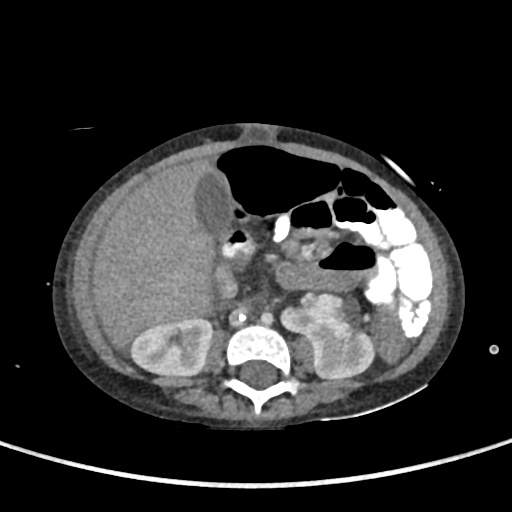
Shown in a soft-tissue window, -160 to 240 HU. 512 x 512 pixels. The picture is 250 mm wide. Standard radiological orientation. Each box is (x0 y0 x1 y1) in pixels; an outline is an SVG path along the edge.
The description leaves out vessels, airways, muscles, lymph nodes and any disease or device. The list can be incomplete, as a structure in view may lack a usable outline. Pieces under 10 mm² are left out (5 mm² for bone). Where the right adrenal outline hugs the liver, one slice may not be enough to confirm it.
Axial CT, 2 y, male, contrast given.
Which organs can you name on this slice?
Liver, gallbladder, small intestine, large intestine, right kidney and left kidney.
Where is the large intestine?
Outline M250 144H270L340 164L366 174L369 182L361 195H347L340 184L282 216L241 225L233 218L232 197L213 162L226 150Z; (213 228 255 300); outline M340 240H348L357 244L364 243L376 251L373 273L364 282L346 292L320 288L287 290L278 283L276 269L279 264L287 261L304 264L313 262L330 251Z; (371 306 410 364).
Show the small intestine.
Outline M371 179L377 181L403 208L431 261V313L423 332L415 340L404 333L398 312L392 305L375 306L362 294L363 286L376 270L378 252L374 246L346 238L288 239L277 244L272 240L275 222L298 206L321 198L339 186L347 197H361Z.
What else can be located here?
Liver: outline M201 159L206 160L208 166L194 178L189 202L196 227L213 243L208 309L198 316L149 325L118 349L102 327L92 288L94 259L102 233L121 203L143 184L170 168Z
Gallbladder: (192 170 231 238)
Right kidney: outline M193 319H204L212 327L203 365L199 372L187 376L159 374L144 369L133 359L132 344L141 332L160 324Z
Left kidney: outline M322 294L336 296L349 328L353 332L365 334L371 342L373 358L363 371L355 375L342 378H325L318 375L315 370L312 343L304 334L288 329L282 321V314L286 309L305 306Z
Bones: outline M234 379L244 383L250 388L257 391L265 390L280 382H290L296 385L295 391L293 393L289 390H285L269 397L260 406L259 412L257 413L253 401L248 396L236 391L226 384L227 382Z; (228 326 289 373)
Skin surface: outline M242 122L309 130L366 152L405 180L445 227L463 273V316L447 358L433 378L416 393L382 409L347 419L259 431L210 429L163 419L126 405L97 387L70 358L54 320L52 277L62 241L80 209L111 176L155 146L199 128Z